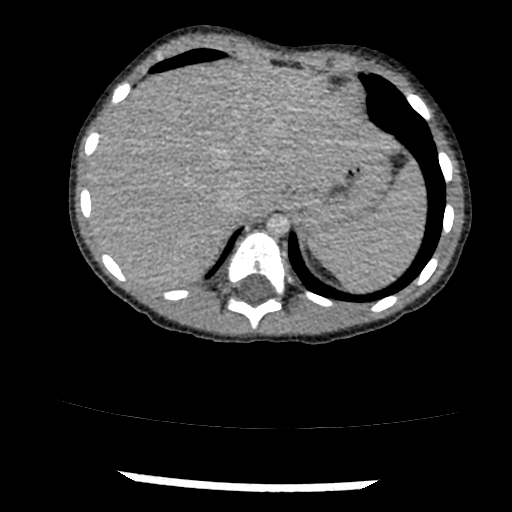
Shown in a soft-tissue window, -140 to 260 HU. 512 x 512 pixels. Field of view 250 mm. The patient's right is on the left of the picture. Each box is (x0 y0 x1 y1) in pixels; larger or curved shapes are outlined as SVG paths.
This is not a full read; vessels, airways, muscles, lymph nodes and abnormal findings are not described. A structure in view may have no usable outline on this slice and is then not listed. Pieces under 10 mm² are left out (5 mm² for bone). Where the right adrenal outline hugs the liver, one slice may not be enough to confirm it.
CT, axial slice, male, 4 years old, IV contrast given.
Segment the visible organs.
[{"structure": "liver", "location": ["outline M212 63L300 71L318 76L337 91L344 104L362 111L375 129L394 139L399 149L393 153L371 152L310 185H289L278 207L237 221L211 262L190 281L165 288L139 285L124 274L99 245L92 231L90 162L103 125L137 88L167 72Z"], "area": "area 99.8 cm²"},
{"structure": "right lung", "location": ["outline M200 48H204L206 50H215L221 53L222 55L215 59H210L207 61H196L194 63H186L169 69H164L162 71L152 70V68L160 62L178 56L185 52H189L191 50H198Z"], "area": "area 1.8 cm²"},
{"structure": "vertebral canal", "location": ["(241 274 271 306)"]},
{"structure": "stomach", "location": ["outline M375 153L386 156L392 165L387 188L379 203L360 217L315 233L307 232L298 210L287 194L288 189L292 186L309 187L318 184Z"], "area": "area 11.5 cm²"},
{"structure": "left lung", "location": ["outline M371 74L392 84L427 125L445 184V204L435 248L421 270L405 286L393 293L365 300L339 299L315 293L302 282L288 254L292 234L303 265L315 279L344 294L368 296L390 287L405 274L422 246L428 222V189L418 160L393 133L370 118L368 91L361 77Z"], "area": "area 15.2 cm²"},
{"structure": "spleen", "location": ["outline M412 161L419 167L426 192L425 220L417 249L405 269L390 283L361 293L349 291L313 256L307 239L310 235L353 222L373 212L383 201L401 168Z"], "area": "area 19.6 cm²"},
{"structure": "heart", "location": ["(340 81 365 109)"], "area": "area 1.4 cm²"},
{"structure": "bone", "location": ["(80 190 90 217)", "(85 133 99 154)", "(102 254 125 280)", "(112 83 129 103)", "(164 290 187 300)", "outline M271 299L278 302L281 307L278 310L266 312L258 320L257 324L254 327L252 326L250 320L244 314L233 311L228 308L231 300L244 302L254 308Z", "outline M255 233L266 234L275 242L278 248L284 271L283 288L280 292L277 291L269 279L260 272V263L257 260L254 262V272L249 273L234 282L230 279L229 268L233 257L241 243L248 236Z", "(306 292 331 306)", "(372 296 396 311)", "(408 94 429 119)", "(418 259 437 284)", "(439 152 452 180)", "(443 205 454 232)"]},
{"structure": "body surface (skin)", "location": ["outline M191 26L231 28L293 46H361L392 58L416 77L439 107L455 136L464 161L471 200L470 226L457 264L431 299L383 327L344 339L323 343L220 342L156 324L100 280L82 255L70 222L68 189L74 144L91 109L114 78L158 39Z"]}]